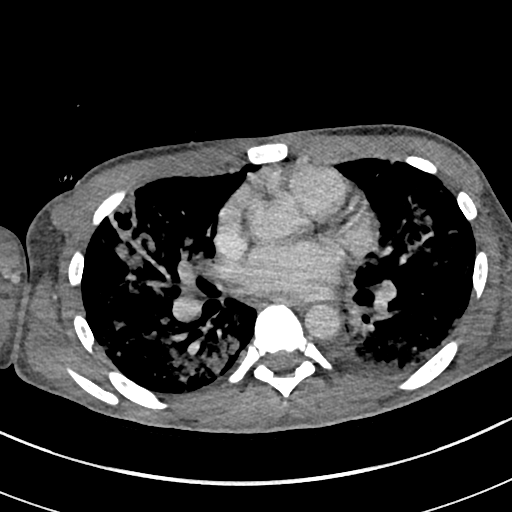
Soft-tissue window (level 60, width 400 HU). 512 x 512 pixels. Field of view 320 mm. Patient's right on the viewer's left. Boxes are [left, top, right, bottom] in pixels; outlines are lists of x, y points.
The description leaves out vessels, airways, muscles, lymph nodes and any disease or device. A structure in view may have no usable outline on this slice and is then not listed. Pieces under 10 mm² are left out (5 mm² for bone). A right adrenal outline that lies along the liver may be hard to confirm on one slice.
Transverse CT slice, 16-year-old boy, contrast given.
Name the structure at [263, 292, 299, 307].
Esophagus.
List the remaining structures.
- Spinal canal: [270, 351, 293, 374]
- Right lung: outline 104,219 108,220 118,238 113,250 129,269 124,278 128,288 132,291 132,283 138,280 132,271 146,262 150,263 165,279 145,279 147,286 156,293 163,288 178,288 171,301 171,314 177,321 189,324 202,316 202,307 209,297 198,286 199,278 215,287 219,293 216,299 222,305 230,298 255,311 253,333 244,347 234,335 225,334 218,327 215,330 216,341 207,341 201,348 206,335 214,327 212,320 216,313 199,326 201,334 183,349 176,345 188,337 188,331 159,335 153,330 145,336 160,341 173,376 184,384 193,376 204,377 207,382 200,387 167,392 140,385 117,367 106,353 107,347 94,336 82,299 82,274 88,244; outline 247,165 254,169 245,174 217,213 211,240 213,254 209,257 202,251 193,251 190,247 194,241 186,236 179,248 176,266 179,280 173,281 166,268 152,256 156,250 153,238 144,231 134,233 138,224 135,192 164,178 222,176 238,172
- Left lung: outline 362,158 404,162 435,176 454,196 471,226 475,241 471,292 465,310 436,346 418,351 405,361 378,361 361,347 374,323 390,315 388,304 397,293 394,284 384,279 373,287 370,304 360,305 353,298 357,290 354,280 359,268 387,256 392,250 389,245 379,242 379,222 365,194 338,169 339,164; [363, 316, 368, 322]
- Bones: [68, 252, 83, 284]; outline 69,369 89,380 104,391 114,395 117,398 117,403 108,403 86,391 72,377 68,371; [74, 316, 93, 351]; outline 119,192 123,192 123,197 121,201 98,223 94,223 93,217 100,205 110,196; outline 111,372 119,373 138,386 147,390 160,403 164,404 165,407 149,408 127,398 119,392 111,382 109,377 109,374; outline 281,304 289,309 299,322 306,344 312,344 330,367 324,367 298,347 291,351 280,349 275,352 266,351 259,356 239,380 230,381 230,377 247,355 248,348 254,344 256,338 255,327 259,314 269,306; [248, 144, 287, 163]; outline 305,361 310,362 314,367 313,372 298,382 286,397 278,389 266,381 257,378 254,375 254,371 256,368 259,365 263,365 272,372 274,377 293,377 295,375 296,369; outline 451,342 454,342 456,344 455,353 449,363 434,378 427,383 413,389 405,389 400,387 443,347; outline 410,156 427,160 435,167 436,170 432,173 410,164 406,160; [457, 192, 476, 219]; [473, 252, 487, 296]
- Skin surface: outline 360,124 414,126 447,138 475,162 510,214 510,359 434,395 381,415 317,429 263,434 197,433 114,419 42,391 13,372 1,369 1,228 16,234 23,233 36,215 77,179 98,164 127,152 194,140 266,136